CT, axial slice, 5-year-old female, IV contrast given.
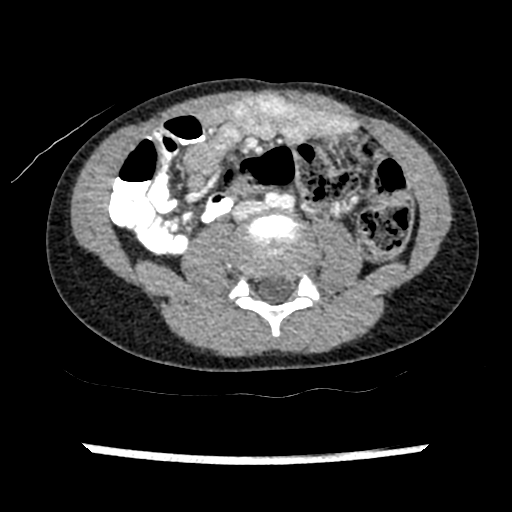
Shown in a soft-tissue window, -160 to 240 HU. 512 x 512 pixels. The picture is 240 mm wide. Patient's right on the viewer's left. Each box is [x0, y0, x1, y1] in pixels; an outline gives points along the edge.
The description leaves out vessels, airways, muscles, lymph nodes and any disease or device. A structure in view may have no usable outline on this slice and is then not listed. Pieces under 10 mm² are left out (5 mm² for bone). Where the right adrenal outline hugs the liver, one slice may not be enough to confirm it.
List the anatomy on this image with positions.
Small intestine at outline 265,92 277,92 327,112 350,114 362,128 351,135 333,139 284,141 278,135 270,141 262,141 253,135 246,136 197,191 184,195 185,203 196,208 197,218 190,242 181,255 155,253 130,227 112,222 108,205 118,166 124,155 153,126 171,116 222,106. Large intestine at outline 296,142 316,142 337,167 355,168 361,175 362,187 329,208 312,214 303,213 292,190 267,190 234,200 220,189 222,171 231,163 277,144; outline 364,139 377,142 401,164 415,198 412,232 406,248 401,254 379,264 373,264 362,256 356,237 356,215 368,204 371,187 371,169 361,164 355,154 357,144. Bones at outline 304,277 308,278 312,283 318,296 308,306 296,309 288,314 280,322 279,332 276,335 272,332 269,322 264,317 251,309 241,307 231,296 233,289 239,282 243,281 247,285 248,294 252,299 274,306 280,305 290,302 298,296 298,287; outline 270,216 281,216 288,219 292,224 290,236 285,241 273,246 262,247 254,242 252,238 251,229 258,220 268,218. Skin surface at outline 232,78 316,82 365,94 400,113 443,152 469,196 477,225 478,257 473,278 463,298 438,326 400,348 349,363 302,369 214,372 157,363 129,353 95,333 69,309 50,273 46,228 54,191 74,154 102,126 142,102 191,84.